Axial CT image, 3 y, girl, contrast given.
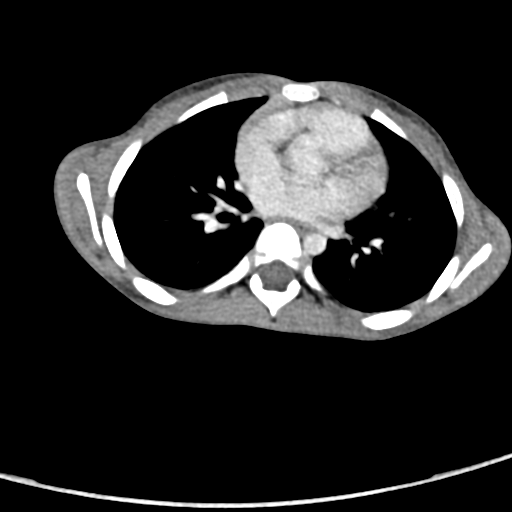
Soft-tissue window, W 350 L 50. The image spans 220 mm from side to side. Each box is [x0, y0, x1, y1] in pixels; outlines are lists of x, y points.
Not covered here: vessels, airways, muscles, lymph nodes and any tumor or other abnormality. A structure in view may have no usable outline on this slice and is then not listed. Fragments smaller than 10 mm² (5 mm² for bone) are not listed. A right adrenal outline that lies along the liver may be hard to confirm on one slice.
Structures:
| Label | Position |
|---|---|
| Right lung | outline 254,98 261,99 261,102 235,130 231,154 235,175 231,178 230,190 242,196 246,204 238,206 212,191 200,190 191,183 186,185 193,194 203,194 213,201 209,210 191,211 187,215 190,220 201,223 204,236 217,235 219,239 234,226 256,220 261,226 251,246 228,269 199,285 177,287 157,281 138,268 126,254 116,230 116,198 124,177 138,155 163,134 205,110 with a hole 217,173 229,185 225,195 214,185 |
| Heart | outline 310,104 335,106 355,114 368,128 385,158 386,178 378,196 358,213 335,222 302,220 263,208 246,189 238,170 238,143 249,127 268,115 |
| Thymus | outline 275,98 287,100 291,102 291,105 267,113 247,125 243,126 250,116 260,107 268,101 |
| Spinal canal | [264, 263, 288, 287] |
| Esophagus | [294, 220, 311, 234] |
| Left lung | outline 373,122 408,143 434,172 453,215 455,239 445,266 424,293 397,307 364,311 341,301 318,277 314,261 328,249 330,242 345,244 352,249 349,265 354,269 360,256 370,256 373,250 382,252 385,240 381,235 373,235 356,245 356,236 348,227 381,207 395,168 395,161 376,134 |
| Bones | outline 81,173 87,176 89,182 90,195 95,214 97,230 101,239 100,244 94,238 90,217 84,199 77,187 77,178; outline 105,215 108,216 112,221 123,257 123,267 114,260 106,245 102,230 102,220; outline 138,141 140,142 140,145 134,158 126,169 115,191 110,196 108,192 108,184 116,164 126,149 134,142; outline 136,277 142,278 156,284 176,300 170,304 161,304 148,298 135,286 133,280; outline 221,92 223,92 226,95 226,99 223,102 211,105 182,120 179,120 179,118 189,109; outline 245,257 247,257 248,259 249,266 247,271 239,279 219,289 206,292 204,291 206,288 229,274; outline 254,274 256,274 259,277 261,281 261,286 264,290 284,292 287,289 290,282 293,280 297,281 299,284 299,289 297,293 289,301 279,307 276,312 272,315 269,308 258,298 250,287 250,280; [255, 224, 299, 267]; [283, 84, 316, 101]; [304, 266, 319, 289]; [362, 310, 411, 329]; outline 377,109 398,126 405,136 404,137 398,134 382,122 373,118 371,115; outline 488,243 491,246 491,250 488,256 476,266 456,287 452,288 448,286 435,299 431,301 427,300 435,283 453,258 456,257 458,259 458,265 454,275 455,278 472,257 485,244; [444, 175, 463, 224] |
| Skin surface | outline 233,73 348,82 384,94 415,112 442,139 473,191 510,227 510,268 464,307 413,331 375,340 179,321 153,313 129,299 94,270 66,236 54,202 54,179 58,167 71,151 120,132 170,92 193,82 |